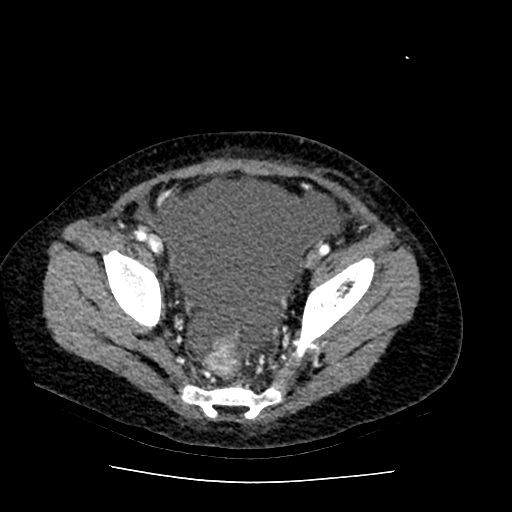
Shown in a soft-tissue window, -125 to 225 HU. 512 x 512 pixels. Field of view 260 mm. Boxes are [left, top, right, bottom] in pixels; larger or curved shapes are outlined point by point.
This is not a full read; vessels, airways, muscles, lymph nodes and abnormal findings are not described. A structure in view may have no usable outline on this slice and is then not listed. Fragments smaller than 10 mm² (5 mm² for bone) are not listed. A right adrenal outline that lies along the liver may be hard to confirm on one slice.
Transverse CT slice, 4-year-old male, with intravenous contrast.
On this slice:
[{"structure": "rectum", "location": ["outline 225,335 234,336 237,339 241,346 243,356 243,367 241,371 229,381 222,380 201,364 203,357 212,349 210,343 211,341"]},
{"structure": "skeleton", "location": ["outline 114,250 138,262 155,276 160,290 160,314 155,324 147,326 140,323 128,314 115,298 109,285 104,263 104,256", "outline 187,386 193,386 207,392 238,387 244,390 249,390 256,396 270,388 273,388 279,392 280,398 276,403 270,403 264,406 257,415 252,418 248,418 245,415 250,409 247,405 214,403 211,407 216,414 211,417 206,414 198,404 193,402 190,403 183,399 182,396 184,394 184,389", "outline 365,258 369,258 373,263 373,273 367,289 350,309 322,334 313,339 300,356 298,355 302,318 308,296 317,287"]},
{"structure": "outer skin contour", "location": ["outline 224,131 283,132 327,144 368,167 412,207 443,253 455,280 461,305 459,356 451,374 435,392 395,415 327,439 278,449 236,451 184,445 119,423 67,401 35,381 19,351 1,300 1,257 28,229 79,186 126,156 171,138"]}]